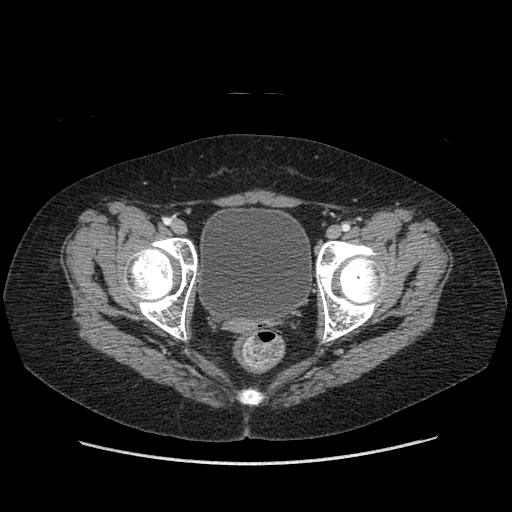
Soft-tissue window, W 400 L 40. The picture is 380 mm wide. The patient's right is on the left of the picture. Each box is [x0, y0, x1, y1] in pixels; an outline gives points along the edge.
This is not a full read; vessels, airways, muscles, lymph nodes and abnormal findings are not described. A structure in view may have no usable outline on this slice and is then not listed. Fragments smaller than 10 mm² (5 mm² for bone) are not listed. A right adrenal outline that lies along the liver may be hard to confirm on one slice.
Pediatric CT, axial slice, 13-year-old girl, IV and oral contrast given.
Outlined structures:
Right femoral head at outline 142,250 155,250 160,252 168,259 171,266 171,287 167,293 157,299 140,298 132,293 126,284 124,275 126,264 134,254. Urinary bladder: outline 242,208 285,212 300,224 305,233 311,258 309,290 305,300 291,311 272,317 229,317 207,309 200,301 204,227 214,213. The rectum is at outline 264,327 272,328 280,334 285,344 285,352 283,358 272,368 265,373 258,374 247,369 238,360 236,345 238,338 245,332. Left femoral head: outline 359,258 373,261 378,265 383,274 383,286 381,291 372,300 366,302 354,301 348,298 343,291 341,283 341,275 345,266 349,262. The other bones are at outline 169,238 180,238 190,241 197,259 194,280 185,305 184,340 166,331 149,319 142,312 139,305 141,302 156,302 165,295 172,296 180,288 182,280 180,260 166,250 153,245 154,242; outline 248,390 252,390 260,396 260,399 256,403 249,403 242,400 243,394; outline 330,241 365,246 371,250 372,253 368,255 356,254 340,262 331,274 330,287 331,292 336,297 356,306 373,304 373,309 370,316 353,329 324,341 322,337 325,330 325,316 316,268 322,246. Skin surface: outline 227,134 285,136 327,144 394,170 457,207 488,244 505,291 503,318 485,365 447,389 358,429 316,439 231,443 186,441 128,427 67,398 36,377 20,354 2,292 14,253 37,212 67,186 100,170 193,140.